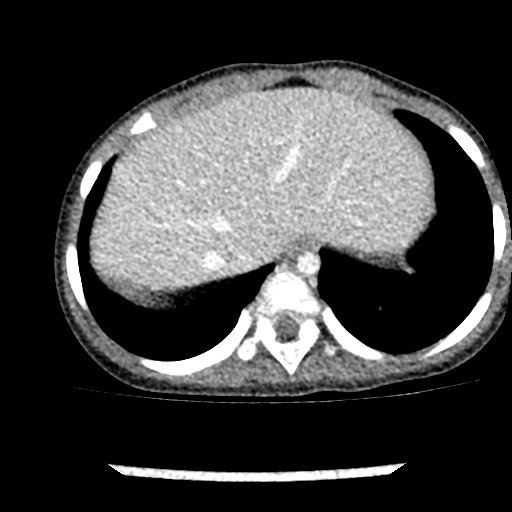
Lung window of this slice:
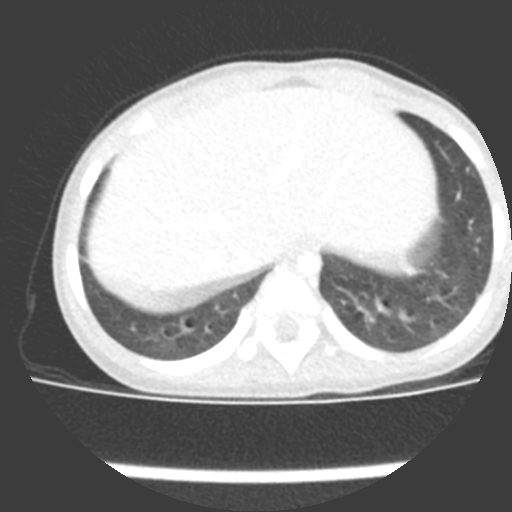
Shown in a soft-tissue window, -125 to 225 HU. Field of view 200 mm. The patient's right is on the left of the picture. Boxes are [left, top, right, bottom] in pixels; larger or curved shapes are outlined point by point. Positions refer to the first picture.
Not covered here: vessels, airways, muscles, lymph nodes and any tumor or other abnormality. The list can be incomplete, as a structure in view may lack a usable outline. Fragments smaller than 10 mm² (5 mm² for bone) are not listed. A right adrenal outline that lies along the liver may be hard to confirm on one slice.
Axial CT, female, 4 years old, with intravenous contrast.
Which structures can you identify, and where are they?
- Spinal canal: [275, 313, 298, 335]
- Right lung: outline 105,170 108,173 89,218 85,236 87,254 83,260 107,291 134,308 163,314 192,308 265,272 255,294 240,309 235,324 208,349 182,359 147,357 127,349 112,338 94,316 80,274 80,238 87,200
- Left lung: outline 402,112 424,118 442,130 475,167 491,208 493,249 483,290 452,329 422,347 410,351 387,351 365,343 349,331 321,295 318,285 324,252 386,274 413,276 420,271 415,265 416,251 440,218 436,172 422,140 397,115
- Esophagus: [294, 236, 318, 251]
- Liver: outline 280,88 315,88 355,98 381,112 407,135 425,159 433,192 431,215 416,238 398,253 383,254 344,247 317,233 303,232 296,234 276,258 210,281 137,295 122,293 107,284 94,265 91,238 112,175 126,151 151,132 200,110 236,96
- Skeleton: [66, 248, 83, 301]; [81, 163, 100, 194]; [133, 115, 153, 132]; outline 243,312 246,312 250,319 243,336 244,340 254,336 261,316 268,319 275,339 280,343 295,342 299,337 301,325 307,320 315,324 317,336 292,371 286,369 261,341 255,344 253,354 246,359 234,350 216,363 183,375 163,373 146,365 146,361 185,360 210,350 232,331; [261, 273, 317, 312]; outline 325,310 329,310 347,332 362,344 377,352 379,356 374,359 367,358 346,349 337,340 327,326 323,316; outline 484,296 489,297 488,306 479,321 473,328 452,345 440,350 435,350 469,315; [451, 128, 482, 164]; [494, 208, 505, 256]
- Outer skin contour: outline 325,59 369,66 432,94 456,110 479,137 504,200 510,207 506,211 511,229 507,299 510,307 498,327 474,355 449,371 361,392 299,397 205,397 145,391 119,381 93,359 74,334 62,308 56,283 58,222 68,186 83,156 94,141 130,108 190,76 237,63